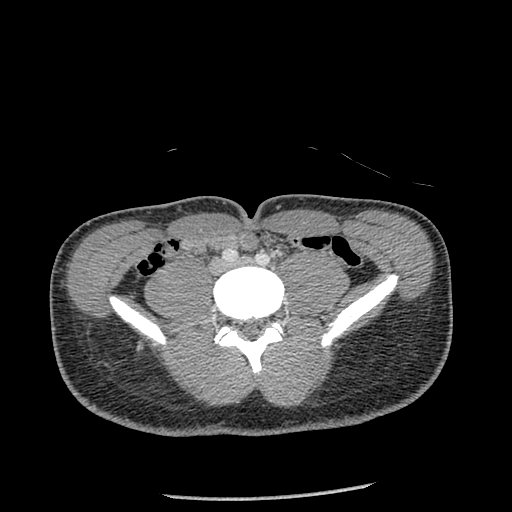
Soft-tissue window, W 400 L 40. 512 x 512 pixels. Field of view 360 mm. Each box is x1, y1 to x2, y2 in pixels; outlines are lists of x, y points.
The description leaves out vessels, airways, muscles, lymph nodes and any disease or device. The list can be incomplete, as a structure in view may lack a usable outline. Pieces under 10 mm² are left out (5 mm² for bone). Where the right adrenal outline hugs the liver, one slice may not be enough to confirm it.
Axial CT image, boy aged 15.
Outlined structures:
Small intestine: outline [222, 235, 234, 236, 236, 239, 235, 246, 231, 248, 205, 246, 187, 251, 180, 251, 159, 271, 149, 277, 140, 277, 134, 270, 137, 260, 154, 242, 162, 238, 171, 236]; 9.4 cm²
Large intestine: x1=238 y1=230 x2=271 y2=251; outline [324, 233, 335, 233, 344, 236, 361, 255, 363, 263, 359, 267, 349, 267, 345, 265, 329, 249, 326, 248, 318, 250, 307, 250, 291, 245, 287, 241, 287, 238, 290, 236]; 9.5 cm²
Bones: outline [112, 298, 116, 298, 123, 302, 139, 315, 155, 324, 163, 335, 164, 341, 161, 343, 155, 340, 125, 320, 113, 307, 110, 301]; outline [245, 266, 268, 270, 281, 281, 283, 299, 279, 307, 272, 313, 263, 317, 238, 319, 225, 314, 217, 306, 214, 298, 216, 282, 225, 273]; outline [275, 323, 277, 323, 281, 328, 281, 338, 278, 341, 270, 342, 266, 345, 260, 356, 261, 368, 257, 372, 252, 370, 248, 358, 237, 347, 223, 346, 217, 343, 215, 340, 218, 332, 222, 328, 227, 327, 234, 330, 242, 339, 252, 342, 259, 338, 267, 328]; outline [389, 276, 395, 276, 397, 279, 393, 289, 372, 308, 352, 322, 341, 333, 334, 336, 328, 344, 324, 345, 322, 343, 322, 338, 331, 329, 331, 325, 338, 315, 356, 300, 385, 281]
Skin surface: outline [286, 194, 394, 202, 425, 216, 441, 235, 451, 272, 451, 342, 439, 374, 418, 398, 400, 409, 355, 425, 260, 436, 165, 436, 147, 433, 104, 419, 75, 398, 58, 368, 50, 326, 52, 267, 60, 247, 75, 229, 109, 212, 196, 196, 225, 198, 250, 211, 270, 198]